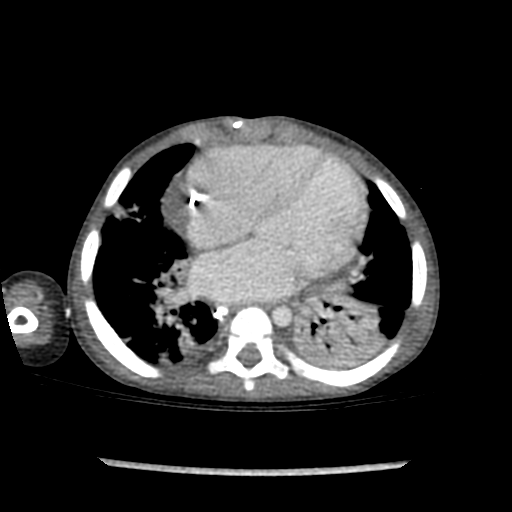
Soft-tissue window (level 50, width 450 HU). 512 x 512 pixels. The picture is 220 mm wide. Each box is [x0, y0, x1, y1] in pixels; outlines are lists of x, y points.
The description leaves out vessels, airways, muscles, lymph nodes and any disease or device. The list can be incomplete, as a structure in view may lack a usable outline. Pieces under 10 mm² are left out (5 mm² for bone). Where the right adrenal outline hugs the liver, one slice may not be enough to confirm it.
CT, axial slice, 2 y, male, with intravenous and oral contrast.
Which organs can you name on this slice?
Vertebral canal, right lung, left lung, heart and esophagus.
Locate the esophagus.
At [213, 305, 229, 318].
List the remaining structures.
Vertebral canal: [238, 345, 259, 364]
Right lung: outline 181,144 190,144 193,152 169,178 157,199 157,209 161,228 177,240 184,255 175,257 149,282 131,278 135,284 149,284 152,294 147,307 152,312 148,321 151,326 155,330 166,328 175,331 174,347 162,349 156,341 155,357 151,360 136,352 131,345 133,337 117,331 100,308 94,289 94,266 102,246 103,229 110,217 119,222 133,220 140,224 148,216 140,214 141,204 134,201 126,205 120,201 130,181 150,159; [192, 303, 215, 341]
Left lung: outline 370,184 375,186 393,211 405,231 411,252 411,296 402,311 401,322 392,335 382,329 380,309 383,306 355,295 356,285 367,278 365,270 374,257 372,253 366,254 362,250 372,212 368,200
Heart: outline 234,143 313,146 337,155 350,166 363,188 365,215 356,247 342,266 276,301 217,302 196,293 190,280 191,254 184,218 188,175 204,152
Bone: [9, 306, 38, 333]; [81, 230, 98, 281]; outline 87,301 94,303 103,318 124,345 140,360 155,369 158,375 154,377 142,376 125,366 109,352 96,335 90,322 86,309; [105, 168, 129, 206]; outline 249,307 257,307 267,316 271,325 271,332 263,336 271,340 274,357 287,367 287,374 283,378 270,372 250,377 249,379 253,382 251,389 245,387 243,377 231,371 212,372 210,370 210,364 222,359 228,350 229,337 232,334 230,328 232,321 240,311 with a hole 247,343 254,343 262,355 262,360 251,369 245,368 235,357; outline 394,344 397,344 395,352 379,370 369,377 347,386 330,385 316,379 306,377 294,368 287,353 289,352 307,364 321,369 342,371 356,368 371,361; [376, 179, 405, 217]; [413, 243, 426, 305]
Body surface (skin): outline 216,116 285,116 342,134 370,152 397,179 421,213 437,260 439,301 435,323 423,348 366,397 355,400 192,400 145,391 117,381 102,372 84,354 73,335 69,337 64,352 43,365 28,361 17,347 1,307 4,303 1,282 17,272 39,272 49,275 64,289 67,266 80,231 114,169 151,138 182,124